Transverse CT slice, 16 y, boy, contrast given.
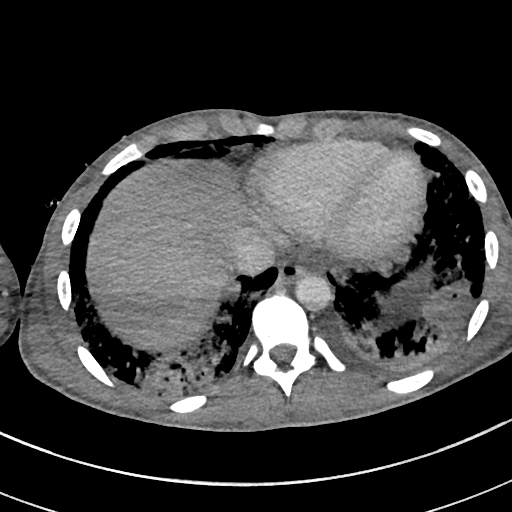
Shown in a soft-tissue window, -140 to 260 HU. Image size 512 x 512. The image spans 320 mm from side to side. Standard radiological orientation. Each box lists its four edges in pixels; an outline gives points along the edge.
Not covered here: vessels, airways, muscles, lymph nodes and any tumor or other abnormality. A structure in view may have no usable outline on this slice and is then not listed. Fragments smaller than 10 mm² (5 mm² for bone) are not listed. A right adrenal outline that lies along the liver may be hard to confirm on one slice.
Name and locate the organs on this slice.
| Label | Position |
|---|---|
| Right lung | outline (134, 162) (140, 163) (140, 165) (120, 179) (101, 201) (101, 206) (87, 238) (85, 263) (83, 268) (85, 275) (83, 286) (85, 291) (83, 293) (73, 291) (70, 282) (70, 254) (82, 214) (103, 184) (117, 170); left=76, top=303, right=87, bottom=321; outline (97, 324) (102, 326) (112, 338) (118, 340) (123, 346) (126, 346) (129, 349) (130, 354) (136, 360) (137, 363) (135, 365) (134, 375) (131, 380) (127, 381) (121, 379) (116, 374) (118, 370) (116, 367) (110, 364) (102, 365) (93, 355) (92, 345) (84, 336) (85, 330) (88, 326); outline (233, 136) (264, 136) (267, 141) (262, 142) (260, 145) (256, 145) (250, 141) (229, 145) (226, 147) (227, 150) (224, 153) (221, 155) (213, 156) (179, 157) (174, 154) (156, 158) (150, 158) (147, 156) (147, 154) (156, 147) (163, 144) (171, 144) (175, 142) (205, 143) (213, 151) (215, 151) (216, 148) (214, 142) (216, 140) (223, 140); outline (237, 303) (243, 304) (243, 306) (249, 310) (251, 314) (251, 321) (245, 338) (235, 349) (227, 339) (221, 336) (223, 331) (220, 329) (220, 327) (222, 325) (230, 325) (232, 323) (233, 313) (231, 309); left=223, top=357, right=233, bottom=369; left=241, top=270, right=271, bottom=291 |
| Liver | outline (164, 160) (218, 160) (225, 163) (237, 177) (247, 210) (272, 242) (274, 259) (261, 272) (255, 275) (238, 273) (226, 283) (206, 329) (195, 339) (172, 349) (152, 350) (123, 340) (104, 321) (90, 293) (86, 260) (94, 227) (110, 192) (142, 168) |
| Heart | outline (352, 140) (389, 144) (422, 171) (425, 178) (424, 203) (413, 237) (403, 247) (371, 258) (318, 253) (274, 240) (260, 225) (244, 195) (246, 178) (257, 159) (270, 150) (290, 144) |
| Spinal canal | left=272, top=344, right=293, bottom=364 |
| Esophagus | left=280, top=261, right=301, bottom=284 |
| Left lung | outline (356, 274) (363, 276) (378, 275) (384, 278) (389, 278) (395, 274) (400, 275) (386, 290) (375, 292) (373, 295) (377, 307) (377, 314) (370, 319) (364, 319) (358, 326) (349, 322) (334, 306) (336, 290) (339, 287) (345, 286); left=377, top=322, right=415, bottom=355; outline (419, 142) (437, 149) (458, 169) (469, 195) (479, 207) (485, 259) (483, 279) (476, 295) (471, 291) (470, 282) (457, 271) (437, 273) (430, 255) (417, 265) (407, 267) (418, 236) (424, 231) (428, 185) (437, 174) (423, 164) (416, 152) (414, 146) |
| Bones | left=57, top=271, right=71, bottom=309; left=61, top=209, right=79, bottom=244; outline (80, 346) (85, 348) (90, 353) (112, 383) (111, 385) (108, 385) (98, 379) (82, 363) (78, 355) (78, 348); outline (132, 144) (135, 145) (141, 153) (141, 155) (119, 166) (114, 171) (108, 174) (103, 173) (106, 165) (115, 156); left=170, top=396, right=205, bottom=412; left=244, top=346, right=256, bottom=364; outline (275, 295) (289, 298) (303, 310) (307, 321) (308, 352) (314, 357) (314, 362) (310, 367) (299, 373) (292, 382) (289, 395) (286, 395) (273, 378) (259, 374) (254, 368) (254, 362) (263, 353) (262, 343) (256, 335) (252, 322) (254, 309) (261, 301) with a hole (284, 342) (297, 347) (291, 363) (294, 368) (285, 373) (275, 369) (276, 365) (268, 355) (270, 348); left=257, top=124, right=272, bottom=133; outline (316, 337) (322, 339) (325, 342) (333, 355) (343, 365) (344, 368) (342, 370) (338, 371) (330, 366) (326, 358) (316, 348) (314, 344) (314, 340); outline (428, 370) (432, 372) (431, 378) (427, 383) (416, 390) (398, 393) (388, 388) (388, 384) (392, 381) (403, 379); outline (411, 128) (418, 128) (428, 131) (437, 136) (440, 142) (437, 145) (431, 145) (422, 141) (414, 137) (408, 131); left=466, top=170, right=486, bottom=201; outline (483, 300) (485, 300) (488, 304) (487, 313) (477, 331) (471, 338) (468, 339) (468, 326) (471, 317) (478, 305); left=485, top=232, right=498, bottom=268 |
| Skin surface | outline (209, 108) (244, 110) (266, 116) (315, 110) (395, 112) (431, 122) (455, 136) (484, 166) (510, 208) (510, 355) (441, 391) (377, 415) (315, 427) (289, 427) (253, 433) (175, 429) (116, 417) (77, 403) (36, 378) (25, 365) (16, 344) (9, 340) (1, 342) (0, 339) (1, 250) (15, 268) (24, 273) (38, 252) (55, 205) (92, 161) (130, 132) (169, 116) |